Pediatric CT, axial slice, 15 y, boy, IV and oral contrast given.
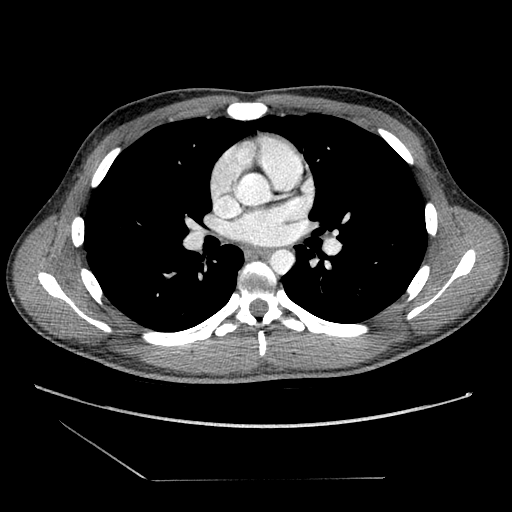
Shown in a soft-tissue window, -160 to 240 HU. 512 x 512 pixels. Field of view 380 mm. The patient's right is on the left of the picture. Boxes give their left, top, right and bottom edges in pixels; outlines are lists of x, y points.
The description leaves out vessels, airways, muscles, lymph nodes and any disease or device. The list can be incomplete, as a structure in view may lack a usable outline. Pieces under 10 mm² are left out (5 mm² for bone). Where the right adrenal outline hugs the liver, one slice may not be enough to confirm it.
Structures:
Vertebral canal: left=249, top=299, right=268, bottom=316
Right lung: outline (194, 118) (228, 118) (240, 122) (262, 119) (262, 129) (256, 129) (232, 143) (213, 163) (209, 173) (211, 208) (201, 221) (186, 213) (183, 215) (187, 232) (181, 245) (186, 250) (201, 257) (204, 241) (212, 236) (221, 246) (236, 246) (243, 254) (243, 262) (237, 270) (235, 286) (223, 306) (190, 327) (159, 331) (129, 317) (106, 296) (88, 262) (84, 246) (85, 220) (96, 189) (114, 161) (128, 147) (159, 126) with a hole (205, 256) (208, 270) (200, 282) (197, 273) (203, 269) (200, 262) with a hole (162, 271) (177, 271) (178, 273) (162, 282); area 128.4 cm²
Left lung: outline (308, 114) (340, 118) (378, 136) (407, 165) (423, 200) (427, 243) (417, 270) (394, 301) (370, 317) (353, 323) (330, 321) (315, 315) (293, 301) (282, 282) (282, 277) (296, 266) (296, 247) (300, 244) (309, 249) (305, 241) (320, 227) (320, 222) (309, 217) (316, 186) (304, 157) (304, 148) (300, 150) (287, 137) (267, 131) (264, 119) (267, 116) (282, 118) with a hole (347, 211) (352, 215) (342, 225) (339, 222) with a hole (335, 227) (340, 231) (338, 238) (343, 245) (338, 254) (328, 258) (321, 251) (321, 241) (317, 236) (326, 228) (331, 230) with a hole (316, 254) (320, 261) (311, 268) (307, 261) with a hole (324, 259) (331, 261) (331, 270) (324, 268); area 114.8 cm²
Heart: outline (262, 132) (289, 141) (303, 158) (313, 181) (314, 197) (307, 214) (313, 224) (312, 229) (286, 245) (261, 246) (234, 241) (221, 235) (210, 222) (210, 179) (218, 159) (242, 139); area 53.9 cm²
Esophagus: left=249, top=248, right=268, bottom=261; area 1.2 cm²
Bone: outline (40, 272) (51, 275) (55, 279) (61, 290) (80, 311) (89, 318) (104, 323) (108, 326) (110, 330) (105, 331) (90, 323) (83, 318) (65, 300) (51, 295) (44, 288) (38, 278) (38, 274); left=71, top=218, right=83, bottom=245; outline (84, 269) (93, 275) (99, 285) (101, 290) (99, 298) (100, 303) (91, 295) (82, 280) (81, 272); outline (116, 148) (119, 149) (118, 153) (111, 162) (102, 179) (96, 185) (93, 186) (91, 184) (92, 178) (99, 165) (103, 159); outline (279, 290) (282, 290) (293, 303) (322, 320) (337, 324) (361, 325) (365, 331) (356, 336) (341, 337) (312, 332) (305, 324) (302, 330) (295, 330) (284, 322) (290, 319) (301, 320) (279, 302) (276, 306) (281, 312) (279, 316) (269, 323) (264, 323) (263, 317) (268, 310) (268, 303) (256, 297) (248, 306) (255, 319) (254, 324) (250, 325) (237, 317) (241, 309) (238, 306) (218, 324) (218, 327) (224, 324) (235, 326) (233, 330) (223, 335) (217, 335) (214, 329) (203, 340) (173, 346) (157, 345) (144, 337) (153, 332) (174, 333) (192, 328) (223, 308) (233, 294) (241, 297) (242, 291) (245, 291) (249, 294) (267, 293) (275, 297); left=228, top=103, right=266, bottom=119; outline (253, 262) (261, 262) (266, 265) (273, 273) (275, 280) (269, 278) (266, 275) (258, 274) (255, 272) (251, 273) (248, 271) (244, 273) (246, 267); left=258, top=331, right=266, bottom=355; outline (380, 129) (396, 137) (405, 146) (412, 157) (411, 163) (404, 159) (390, 145) (380, 134); outline (470, 249) (473, 250) (475, 253) (475, 260) (471, 269) (466, 274) (455, 278) (427, 307) (409, 319) (408, 314) (414, 308) (429, 301) (442, 289) (451, 277) (463, 255); outline (424, 266) (427, 266) (429, 269) (428, 277) (418, 293) (414, 297) (409, 299) (410, 293) (408, 291) (408, 287) (418, 271); left=425, top=204, right=437, bottom=234
Body surface (skin): outline (297, 86) (356, 88) (399, 104) (430, 134) (459, 187) (498, 223) (510, 244) (510, 266) (494, 295) (471, 319) (422, 349) (353, 375) (255, 383) (174, 383) (131, 375) (71, 353) (38, 334) (22, 318) (10, 298) (6, 281) (11, 251) (59, 185) (84, 140) (110, 113) (130, 102) (169, 90) (220, 88) (255, 92)